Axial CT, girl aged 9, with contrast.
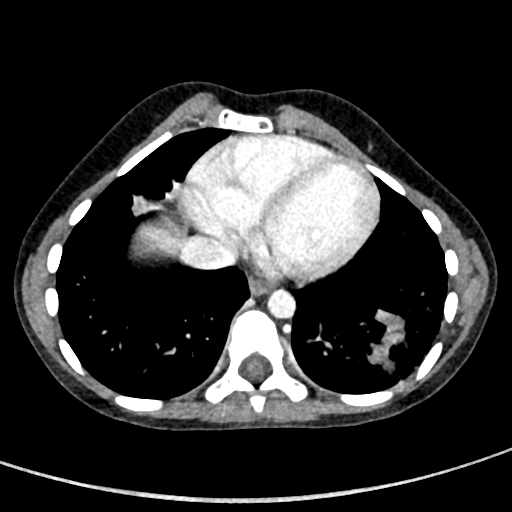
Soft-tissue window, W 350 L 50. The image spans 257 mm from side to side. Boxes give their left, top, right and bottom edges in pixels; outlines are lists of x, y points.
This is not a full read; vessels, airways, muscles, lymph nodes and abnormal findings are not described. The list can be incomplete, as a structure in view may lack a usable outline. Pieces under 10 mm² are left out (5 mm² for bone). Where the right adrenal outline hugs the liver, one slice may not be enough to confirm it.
On this slice:
Right lung: outline (209, 128) (221, 130) (224, 135) (192, 161) (181, 179) (172, 176) (169, 186) (162, 187) (158, 197) (143, 191) (129, 193) (131, 202) (119, 213) (129, 213) (133, 220) (123, 237) (119, 267) (130, 287) (171, 283) (183, 274) (234, 268) (245, 277) (248, 295) (229, 320) (223, 346) (211, 370) (196, 385) (168, 397) (128, 395) (94, 375) (64, 334) (58, 294) (58, 269) (64, 247) (92, 205) (119, 178) (173, 138) with a hole (204, 308) (208, 316) (214, 317) (212, 322) (199, 318) with a hole (118, 337) (122, 339) (124, 348) (116, 359) (117, 352) (108, 350) (117, 344) with a hole (156, 340) (162, 349) (178, 343) (182, 347) (182, 355) (161, 358) (162, 370) (154, 364) (141, 378) (141, 371) (153, 360) (151, 354) (155, 349) (151, 343)
Liver: outline (162, 218) (178, 221) (185, 227) (185, 235) (181, 243) (179, 253) (175, 256) (141, 255) (136, 253) (133, 248) (133, 241) (137, 232) (146, 223)
Heart: outline (250, 134) (287, 134) (302, 138) (353, 160) (368, 173) (379, 197) (378, 214) (364, 242) (343, 263) (307, 282) (274, 281) (224, 242) (196, 228) (181, 213) (177, 203) (179, 191) (195, 162) (225, 138)
Spinal canal: outline (253, 353) (260, 354) (271, 362) (271, 373) (267, 378) (260, 383) (252, 383) (246, 380) (241, 376) (238, 370) (238, 364) (247, 356)
Esophagus: left=249, top=274, right=270, bottom=294
Left lung: outline (379, 181) (404, 198) (435, 236) (443, 255) (445, 294) (437, 329) (429, 346) (419, 356) (410, 342) (408, 331) (420, 322) (411, 317) (410, 307) (404, 314) (378, 306) (369, 320) (341, 319) (332, 313) (331, 318) (336, 324) (341, 322) (343, 329) (332, 330) (329, 338) (323, 335) (324, 315) (321, 311) (317, 317) (316, 333) (310, 333) (303, 341) (308, 349) (317, 345) (316, 353) (324, 358) (334, 362) (340, 358) (351, 364) (365, 363) (395, 379) (386, 387) (365, 393) (337, 391) (315, 381) (296, 358) (292, 331) (300, 308) (297, 296) (301, 290) (341, 274) (370, 245) (382, 223) with a hole (427, 303) (434, 308) (432, 316) (418, 313) with a hole (416, 327) (426, 332) (423, 338) (413, 335); left=347, top=330, right=365, bottom=358; left=397, top=353, right=410, bottom=373
Left nipple region: left=366, top=135, right=374, bottom=157
Bones: left=45, top=288, right=57, bottom=315; left=47, top=244, right=61, bottom=272; left=59, top=340, right=82, bottom=373; left=69, top=200, right=90, bottom=224; outline (119, 396) (156, 400) (159, 401) (161, 405) (156, 410) (132, 410) (121, 406) (116, 401) (116, 398); outline (166, 132) (168, 132) (171, 135) (169, 138) (157, 146) (125, 173) (120, 175) (117, 174) (119, 169) (132, 156); outline (253, 311) (265, 314) (273, 322) (282, 349) (282, 366) (291, 378) (305, 387) (306, 395) (302, 399) (294, 401) (276, 387) (268, 390) (260, 388) (273, 373) (273, 367) (271, 362) (256, 350) (246, 356) (237, 369) (237, 373) (253, 389) (234, 390) (215, 403) (206, 398) (207, 390) (225, 374) (230, 365) (228, 347) (236, 319) (245, 312); outline (223, 110) (228, 110) (245, 116) (266, 118) (271, 123) (272, 128) (270, 131) (250, 132) (233, 129) (229, 127) (221, 127) (219, 125) (218, 119) (220, 113); left=250, top=395, right=264, bottom=411; outline (384, 391) (391, 392) (389, 398) (382, 402) (367, 406) (351, 405) (346, 403) (341, 398) (343, 395) (362, 395); outline (367, 165) (376, 167) (393, 178) (403, 188) (404, 193) (402, 194) (388, 185) (378, 176) (375, 175) (367, 167); left=417, top=343, right=441, bottom=379; left=422, top=210, right=441, bottom=233; left=444, top=292, right=457, bottom=322; left=445, top=250, right=458, bottom=275
Skin surface: outline (182, 82) (209, 82) (251, 93) (310, 89) (339, 96) (378, 122) (464, 204) (491, 246) (497, 284) (491, 310) (475, 347) (444, 386) (396, 415) (358, 425) (168, 430) (143, 427) (104, 415) (81, 402) (56, 380) (30, 343) (16, 310) (14, 272) (22, 240) (36, 214) (61, 181) (124, 114) (150, 94)